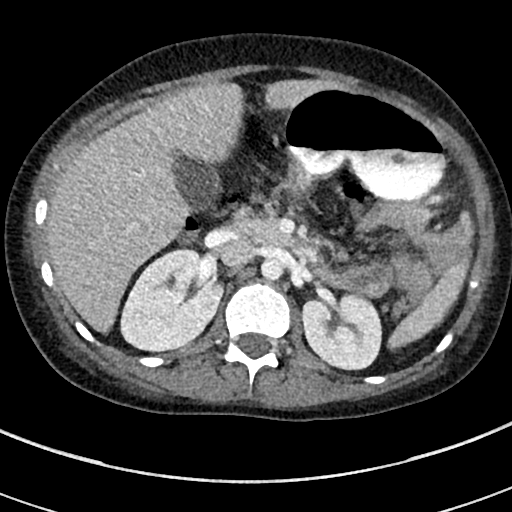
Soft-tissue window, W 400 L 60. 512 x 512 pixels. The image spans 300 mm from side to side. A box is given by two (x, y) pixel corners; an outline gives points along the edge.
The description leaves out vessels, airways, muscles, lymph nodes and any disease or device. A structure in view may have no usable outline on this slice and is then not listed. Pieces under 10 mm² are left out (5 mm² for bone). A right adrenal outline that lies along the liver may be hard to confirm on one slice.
Transverse CT slice, boy, 7 years old, contrast given.
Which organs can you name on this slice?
Liver, right kidney, gallbladder, large intestine, duodenum, spinal canal, pancreas, stomach, left kidney, small intestine and spleen.
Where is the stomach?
Outline (323, 88) (344, 88) (373, 94) (405, 108) (425, 122) (449, 151) (450, 162) (441, 183) (418, 199) (384, 199) (373, 193) (346, 162) (318, 183) (307, 200) (286, 201) (281, 192) (288, 163) (282, 139) (284, 120) (296, 101); about 49.2 cm² on this slice.
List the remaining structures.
- Liver: outline (218, 82) (240, 84) (244, 91) (244, 117) (237, 144) (219, 163) (186, 150) (174, 151) (168, 156) (167, 178) (187, 211) (185, 219) (174, 238) (132, 273) (111, 328) (102, 335) (70, 305) (50, 265) (47, 222) (60, 178) (73, 157) (112, 126) (187, 89); outline (281, 79) (325, 79) (338, 81) (344, 85) (327, 85) (310, 89) (298, 96) (287, 105) (277, 109) (273, 109) (266, 106) (264, 103) (264, 90) (270, 83); about 89.8 cm² on this slice
- Right kidney: outline (175, 249) (192, 250) (200, 256) (199, 268) (185, 298) (213, 278) (218, 278) (223, 284) (220, 301) (205, 328) (187, 343) (164, 351) (138, 349) (126, 342) (120, 333) (119, 321) (126, 298) (142, 271) (161, 255); about 25.0 cm² on this slice
- Gallbladder: (169, 153)-(221, 212); about 7.9 cm² on this slice
- Large intestine: (175, 214)-(202, 246); outline (233, 191) (237, 191) (240, 193) (242, 198) (241, 204) (224, 216) (219, 218) (215, 217) (213, 215) (214, 208) (227, 193); outline (346, 168) (353, 173) (373, 197) (373, 200) (367, 209) (355, 219) (348, 213) (339, 201) (334, 193) (332, 185) (336, 176); (381, 294)-(415, 326); about 10.5 cm² on this slice
- Duodenum: (203, 222)-(250, 247); (290, 238)-(323, 265); about 5.1 cm² on this slice
- Spinal canal: (240, 332)-(269, 357)
- Pancreas: (240, 217)-(292, 246); about 3.6 cm² on this slice
- Left kidney: outline (346, 293) (357, 294) (366, 299) (377, 312) (381, 326) (381, 344) (377, 356) (371, 364) (360, 369) (341, 369) (329, 364) (314, 352) (304, 335) (304, 303) (317, 300) (326, 306) (331, 313) (328, 325) (332, 330) (340, 323) (339, 300); about 15.7 cm² on this slice
- Small intestine: outline (437, 193) (443, 197) (438, 217) (444, 226) (449, 226) (464, 209) (472, 212) (473, 242) (440, 273) (418, 302) (410, 293) (395, 288) (373, 299) (355, 291) (334, 289) (315, 276) (314, 272) (329, 255) (330, 240) (338, 240) (352, 254) (365, 258) (380, 257) (384, 253) (376, 238) (361, 240) (353, 235) (356, 224) (378, 200) (414, 201); about 34.9 cm² on this slice
- Spleen: outline (469, 251) (472, 253) (471, 264) (448, 315) (417, 341) (397, 349) (387, 350) (388, 338) (398, 323) (421, 303) (441, 275); about 10.0 cm² on this slice
- Skeleton: (36, 200)-(46, 223); (42, 262)-(52, 285); (76, 322)-(93, 340); (140, 357)-(162, 366); outline (230, 343) (232, 343) (253, 360) (260, 358) (272, 351) (277, 360) (277, 365) (274, 367) (270, 365) (261, 366) (255, 372) (253, 379) (250, 383) (248, 367) (243, 362) (237, 360) (230, 362) (225, 358); outline (255, 284) (267, 285) (280, 294) (287, 304) (289, 323) (285, 332) (279, 337) (275, 338) (256, 331) (239, 333) (234, 337) (230, 336) (226, 321) (228, 304) (240, 289); (366, 376)-(384, 383); (436, 334)-(451, 351); (470, 282)-(477, 287)
- Outer skin contour: outline (241, 32) (337, 38) (392, 54) (431, 78) (462, 110) (485, 144) (510, 194) (510, 300) (483, 357) (467, 375) (442, 393) (386, 413) (328, 421) (154, 413) (113, 403) (75, 386) (47, 362) (29, 336) (10, 289) (1, 252) (1, 224) (16, 175) (34, 143) (81, 95) (131, 60) (168, 44)